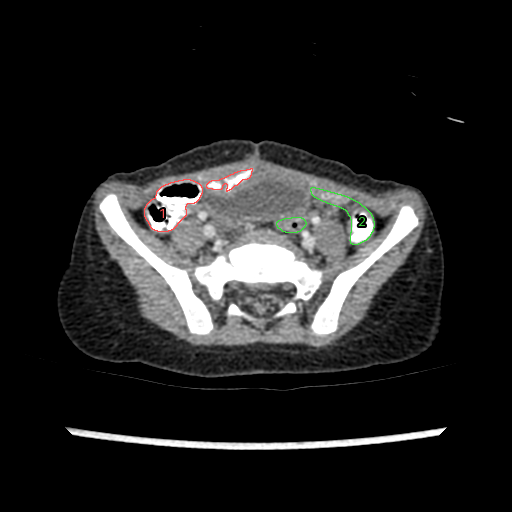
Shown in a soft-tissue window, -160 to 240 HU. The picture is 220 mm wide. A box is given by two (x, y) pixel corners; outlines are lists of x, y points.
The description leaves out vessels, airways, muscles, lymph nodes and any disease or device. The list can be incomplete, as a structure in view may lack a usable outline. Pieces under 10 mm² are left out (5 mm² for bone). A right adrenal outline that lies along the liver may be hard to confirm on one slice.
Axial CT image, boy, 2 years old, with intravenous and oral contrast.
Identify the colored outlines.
1: small intestine
2: large intestine
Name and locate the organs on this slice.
The small intestine is at (144, 179)-(202, 231); (206, 168)-(252, 191). The urinary bladder is at outline (258, 178) (280, 178) (297, 184) (307, 194) (307, 206) (291, 215) (243, 220) (223, 219) (206, 207) (204, 203) (206, 194) (210, 192) (226, 193). Large intestine: (276, 217)-(306, 232); outline (311, 187) (347, 196) (364, 206) (371, 213) (374, 221) (373, 231) (370, 236) (358, 244) (350, 243) (349, 240) (351, 220) (347, 212) (338, 206) (314, 197) (310, 191). Bones at outline (111, 194) (116, 197) (126, 221) (139, 240) (164, 262) (187, 273) (194, 295) (202, 302) (209, 314) (212, 328) (207, 333) (198, 334) (190, 330) (182, 307) (163, 276) (109, 224) (100, 209) (100, 204); outline (250, 243) (274, 244) (285, 248) (294, 255) (295, 260) (303, 262) (312, 271) (320, 272) (320, 283) (310, 297) (307, 299) (297, 297) (297, 287) (290, 281) (246, 282) (232, 279) (223, 284) (220, 297) (213, 298) (208, 287) (196, 277) (196, 269) (210, 265) (219, 256) (223, 256) (229, 263) (231, 250); (228, 304)-(242, 315); (277, 302)-(295, 315); outline (404, 206) (412, 209) (417, 218) (417, 224) (384, 252) (354, 282) (341, 305) (335, 330) (325, 334) (316, 333) (312, 328) (314, 318) (329, 295) (335, 279) (342, 272) (361, 263) (383, 242). Skin surface: outline (225, 139) (289, 144) (364, 174) (405, 184) (422, 195) (439, 232) (444, 281) (439, 325) (433, 339) (420, 354) (400, 363) (340, 373) (199, 378) (143, 365) (96, 359) (71, 341) (59, 317) (57, 294) (80, 216) (94, 191) (114, 175) (151, 166) (191, 148).